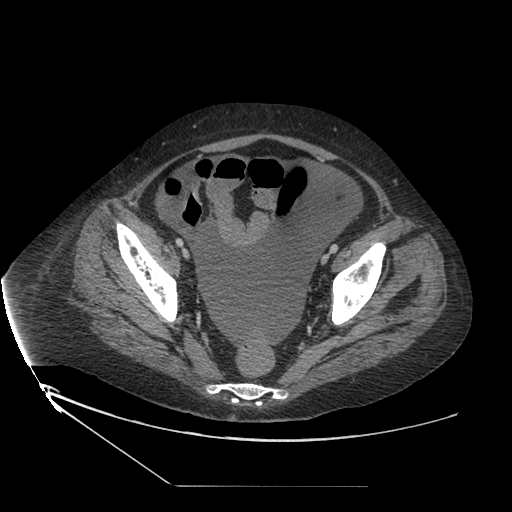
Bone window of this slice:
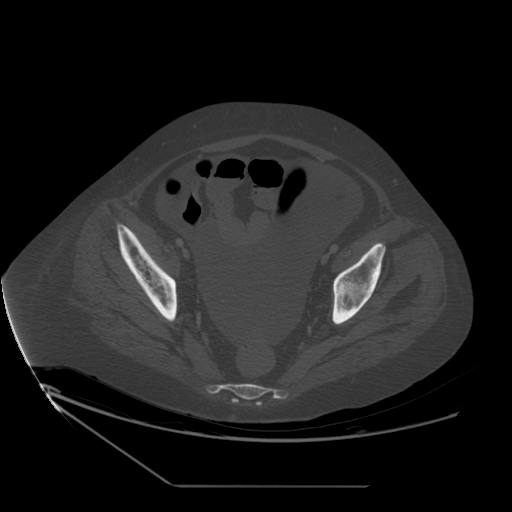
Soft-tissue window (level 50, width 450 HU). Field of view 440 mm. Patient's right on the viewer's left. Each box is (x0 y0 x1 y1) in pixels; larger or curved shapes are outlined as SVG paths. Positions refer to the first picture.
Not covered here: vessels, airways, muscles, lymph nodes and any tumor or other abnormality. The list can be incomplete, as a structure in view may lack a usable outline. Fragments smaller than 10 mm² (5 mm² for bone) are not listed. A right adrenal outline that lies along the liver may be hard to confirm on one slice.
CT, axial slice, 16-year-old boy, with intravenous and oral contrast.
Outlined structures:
- Small bowel: (179 181 203 228); outline M231 154L244 160L271 155L286 166L277 188L276 210L269 227L255 241L238 246L223 241L212 204L206 195V185L193 171L194 162L199 158H209L214 162Z
- Large bowel: (162 177 183 196); (277 164 309 221)
- Rectum: (235 333 275 379)
- Bone: outline M118 223L127 226L155 262L175 280L177 312L173 321L164 320L153 309L147 296L127 268L120 254L116 230Z; outline M217 384H256L265 388L278 390L280 394H286V396L281 399H277L273 396V393L271 391H267L258 397L252 399H245L238 396L229 389H221L216 393H210L207 390L209 386Z; outline M373 242H381L385 246L381 262V272L375 289L370 298L355 315L341 324H335L332 320L333 281L341 271L357 261Z
- Body surface (skin): outline M230 102L305 106L345 120L371 138L393 160L434 211L459 248L473 300L471 323L465 338L438 368L401 391L367 405L338 409L304 421L260 425L213 421L177 413L138 399L75 369L34 368L28 364L16 342L1 297V276L10 264L73 200L158 130L200 108Z